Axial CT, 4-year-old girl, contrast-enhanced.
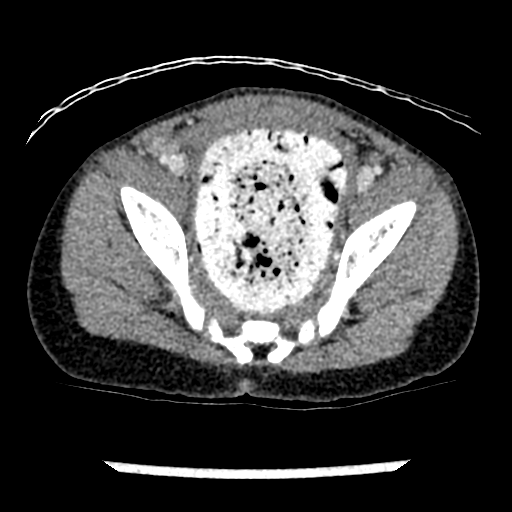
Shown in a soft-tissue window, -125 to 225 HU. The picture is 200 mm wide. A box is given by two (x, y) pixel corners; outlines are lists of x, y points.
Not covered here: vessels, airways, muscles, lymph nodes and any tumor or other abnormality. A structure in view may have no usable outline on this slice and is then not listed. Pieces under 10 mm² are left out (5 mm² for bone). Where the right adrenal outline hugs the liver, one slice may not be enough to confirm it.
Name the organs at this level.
Urinary bladder and rectum.
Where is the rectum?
Outline (262, 124) (296, 126) (324, 134) (343, 148) (350, 162) (340, 222) (325, 272) (308, 298) (275, 315) (241, 311) (222, 300) (200, 270) (193, 237) (194, 178) (204, 147) (221, 132).
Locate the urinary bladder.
Outline (261, 105) (288, 106) (312, 114) (337, 128) (349, 139) (351, 145) (346, 148) (336, 139) (321, 131) (281, 122) (243, 124) (230, 127) (214, 134) (197, 147) (188, 147) (176, 140) (175, 134) (181, 128).
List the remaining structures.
Bones: outline (123, 187) (133, 188) (158, 202) (174, 217) (181, 228) (188, 261) (187, 284) (190, 287) (190, 294) (204, 311) (200, 329) (190, 324) (173, 284) (143, 250) (135, 236) (121, 198); outline (213, 320) (216, 321) (224, 338) (234, 338) (239, 336) (243, 332) (243, 324) (249, 320) (271, 322) (277, 325) (277, 334) (279, 337) (288, 342) (292, 342) (294, 345) (286, 356) (275, 363) (268, 360) (268, 355) (278, 346) (274, 340) (267, 342) (246, 340) (243, 344) (249, 349) (252, 357) (248, 362) (241, 363) (225, 345) (212, 339) (209, 326); (299, 320)-(314, 343); outline (409, 201) (415, 204) (415, 211) (401, 237) (348, 298) (335, 326) (328, 333) (320, 335) (318, 313) (330, 298) (346, 240) (361, 225) (393, 206)
Skin surface: outline (246, 85) (298, 88) (331, 96) (420, 149) (451, 177) (465, 206) (475, 239) (479, 304) (471, 338) (448, 368) (426, 379) (376, 395) (304, 403) (255, 398) (200, 399) (105, 386) (71, 376) (46, 353) (30, 318) (28, 273) (42, 225) (70, 176) (96, 149) (135, 126) (222, 90)